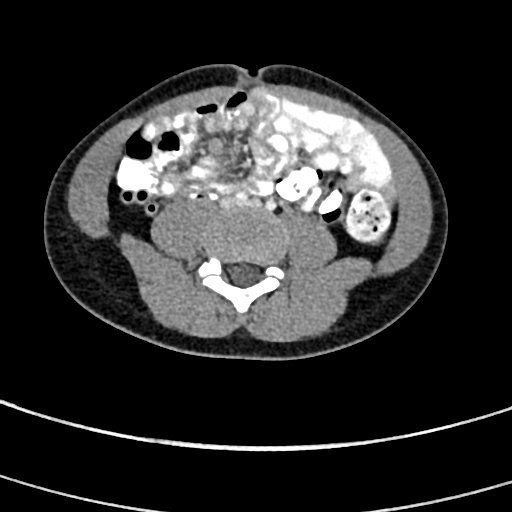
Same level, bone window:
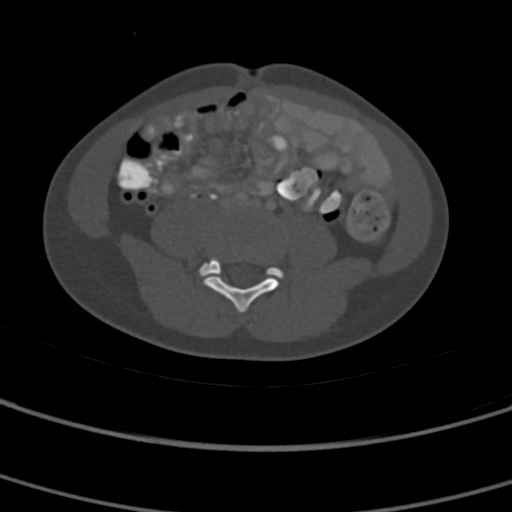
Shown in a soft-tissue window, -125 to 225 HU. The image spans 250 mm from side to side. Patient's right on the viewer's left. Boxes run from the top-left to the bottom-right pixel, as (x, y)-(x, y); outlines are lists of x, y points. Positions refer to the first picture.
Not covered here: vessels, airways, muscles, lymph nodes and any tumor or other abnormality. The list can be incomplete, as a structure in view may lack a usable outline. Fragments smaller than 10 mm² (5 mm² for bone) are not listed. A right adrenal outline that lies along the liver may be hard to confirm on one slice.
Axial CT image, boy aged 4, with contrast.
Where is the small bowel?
Outline (250, 86) (263, 86) (292, 100) (360, 122) (387, 159) (395, 188) (395, 206) (391, 208) (383, 194) (375, 189) (359, 187) (350, 192) (341, 174) (304, 158) (277, 170) (272, 178) (272, 191) (266, 195) (258, 195) (248, 189) (221, 194) (191, 181) (178, 191) (163, 196) (147, 186) (118, 185) (118, 169) (123, 156) (134, 162) (145, 162) (155, 154) (154, 145) (145, 130) (149, 121) (185, 112) (202, 103) (222, 102) (232, 91); area 45.9 cm².
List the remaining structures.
Large bowel: outline (137, 188) (148, 188) (153, 191) (157, 201) (157, 212) (154, 215) (148, 215) (145, 209) (137, 203) (130, 203) (125, 205) (120, 200) (119, 195) (123, 189); outline (141, 125) (143, 126) (143, 130) (146, 137) (153, 146) (153, 155) (146, 160) (133, 159) (129, 157) (124, 150) (124, 144) (129, 135); (188, 184)-(217, 199); outline (301, 160) (340, 176) (351, 197) (360, 189) (381, 195) (392, 221) (380, 243) (362, 243) (349, 236) (341, 223) (323, 224) (315, 213) (301, 211) (298, 201) (285, 200) (277, 194) (274, 188) (275, 175); area 16.6 cm²
Bone: outline (212, 258) (215, 258) (220, 263) (221, 270) (218, 275) (221, 279) (227, 284) (237, 288) (248, 288) (264, 280) (269, 276) (266, 273) (266, 270) (270, 267) (276, 267) (281, 270) (283, 276) (281, 278) (276, 278) (279, 283) (277, 287) (259, 295) (249, 304) (245, 311) (240, 312) (229, 299) (203, 283) (205, 277) (200, 275) (199, 269) (205, 262) (208, 262)
Body surface (skin): outline (207, 64) (247, 68) (287, 64) (317, 72) (373, 105) (399, 126) (424, 153) (445, 196) (448, 217) (445, 246) (437, 269) (423, 293) (386, 328) (353, 345) (312, 357) (285, 360) (206, 357) (167, 349) (121, 331) (86, 310) (62, 286) (52, 269) (44, 243) (46, 197) (60, 164) (86, 134) (124, 104) (174, 74)